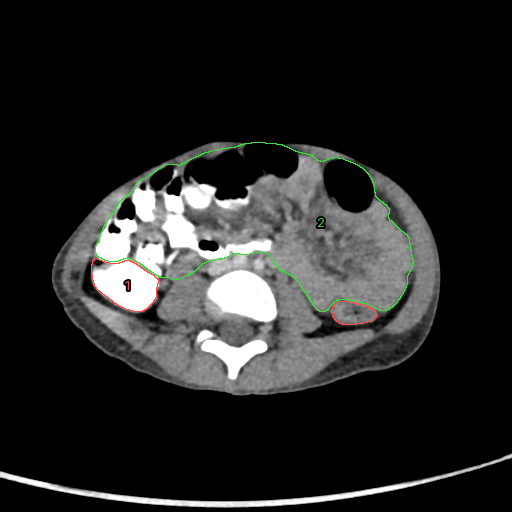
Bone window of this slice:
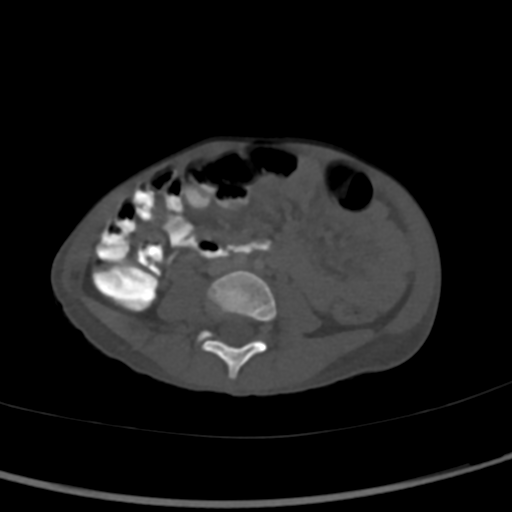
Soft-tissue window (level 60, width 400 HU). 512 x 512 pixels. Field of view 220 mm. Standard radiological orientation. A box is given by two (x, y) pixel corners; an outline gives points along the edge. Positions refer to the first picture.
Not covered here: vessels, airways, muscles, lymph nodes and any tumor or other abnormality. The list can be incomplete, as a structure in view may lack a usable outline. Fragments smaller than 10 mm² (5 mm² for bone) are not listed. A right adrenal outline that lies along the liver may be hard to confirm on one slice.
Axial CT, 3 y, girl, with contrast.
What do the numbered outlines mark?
1: large intestine
2: small intestine
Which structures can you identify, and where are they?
| Label | Position |
|---|---|
| Small intestine | outline (251, 142) (282, 144) (321, 161) (343, 158) (369, 174) (375, 195) (389, 208) (389, 219) (407, 234) (413, 259) (406, 287) (392, 307) (379, 310) (366, 303) (339, 299) (327, 310) (319, 311) (299, 283) (280, 270) (264, 252) (235, 253) (210, 260) (178, 279) (160, 277) (129, 258) (107, 261) (96, 255) (95, 245) (104, 224) (118, 202) (139, 180) (165, 164) (179, 165) (204, 152) |
| Large intestine | outline (94, 258) (110, 263) (130, 260) (153, 274) (158, 279) (156, 297) (153, 302) (142, 311) (132, 311) (114, 303) (94, 286) (91, 274) (91, 264); outline (339, 301) (349, 301) (368, 306) (375, 311) (376, 317) (371, 321) (363, 323) (339, 323) (334, 319) (331, 312) (332, 306) |
| Skeleton | outline (204, 330) (207, 330) (212, 334) (209, 338) (211, 340) (219, 340) (229, 346) (238, 348) (251, 341) (261, 340) (265, 342) (267, 347) (264, 351) (254, 354) (243, 364) (239, 368) (235, 378) (232, 379) (228, 376) (228, 366) (226, 363) (214, 353) (205, 351) (201, 348) (203, 341) (198, 341) (197, 337); outline (240, 271) (255, 275) (269, 287) (276, 309) (275, 316) (269, 321) (257, 320) (238, 313) (223, 312) (209, 298) (208, 291) (218, 278) |
| Outer skin contour | outline (261, 134) (286, 134) (300, 142) (319, 144) (335, 151) (339, 149) (383, 171) (412, 197) (430, 226) (440, 266) (435, 315) (422, 343) (410, 356) (391, 367) (310, 389) (267, 395) (237, 395) (181, 387) (146, 375) (100, 350) (70, 320) (54, 290) (54, 263) (70, 234) (97, 203) (134, 176) (204, 142) (250, 139) |